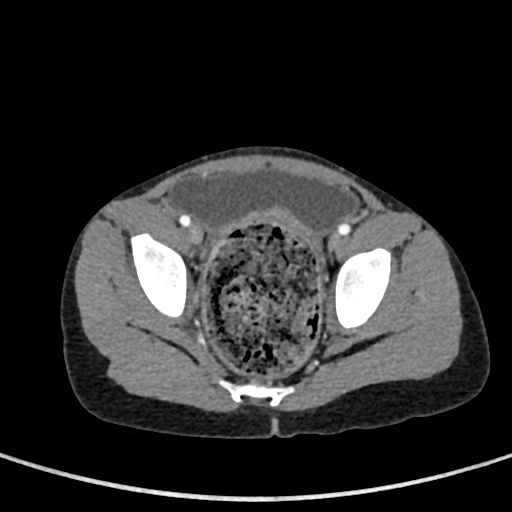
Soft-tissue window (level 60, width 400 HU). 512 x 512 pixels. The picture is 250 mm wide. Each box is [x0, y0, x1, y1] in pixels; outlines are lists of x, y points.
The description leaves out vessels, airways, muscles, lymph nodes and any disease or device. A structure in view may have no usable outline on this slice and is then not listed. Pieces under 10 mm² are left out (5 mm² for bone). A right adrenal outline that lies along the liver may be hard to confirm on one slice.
Transverse CT slice, girl aged 5, contrast given.
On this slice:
| Organ or tissue | Where |
|---|---|
| Urinary bladder | outline 256,167 279,168 333,182 352,192 359,206 352,215 317,235 279,208 251,213 224,229 213,230 176,209 170,202 170,186 181,177 |
| Rectum | outline 257,219 281,222 304,235 315,248 320,267 322,313 315,347 298,369 275,378 248,377 228,367 207,337 200,308 202,276 214,246 231,229 |
| Uterus and cervix | outline 268,210 280,210 284,212 300,225 305,231 300,231 283,221 273,218 260,217 241,221 250,215 |
| Bones | outline 144,233 174,251 183,262 186,274 186,293 182,312 178,316 169,316 161,312 150,301 140,283 134,263 131,239; outline 221,381 230,384 233,388 254,385 256,387 265,388 292,388 293,390 285,394 276,405 270,404 272,400 270,396 255,397 245,393 239,396 239,401 236,401 233,399 231,392 220,383; outline 377,248 384,249 390,254 390,271 382,298 363,323 354,327 344,327 338,319 335,305 338,274 351,257 |
| Skin surface | outline 255,145 297,148 326,158 408,205 447,240 469,278 489,344 487,378 475,396 449,411 388,427 276,439 205,439 142,431 104,421 80,403 70,384 64,361 60,297 68,257 81,229 106,202 143,180 206,154 |